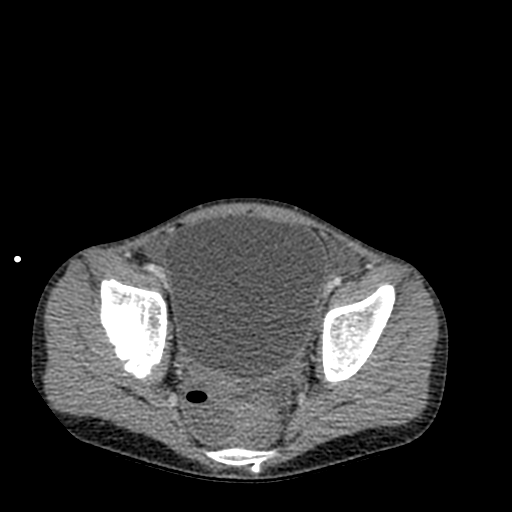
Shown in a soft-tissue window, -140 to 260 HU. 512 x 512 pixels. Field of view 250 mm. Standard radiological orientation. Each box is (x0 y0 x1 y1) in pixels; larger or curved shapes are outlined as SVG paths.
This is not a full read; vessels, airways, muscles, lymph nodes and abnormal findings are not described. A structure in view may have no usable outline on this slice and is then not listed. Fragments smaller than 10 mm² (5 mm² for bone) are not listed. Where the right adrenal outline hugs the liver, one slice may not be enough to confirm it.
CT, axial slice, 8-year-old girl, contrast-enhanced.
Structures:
- Bladder: outline M246 211L308 226L322 240L328 255L327 276L303 357L289 369L266 378L231 377L183 354L176 336L172 292L162 258L168 239L189 223L204 217Z
- Rectum: outline M198 379L216 383L293 379L298 382L299 391L292 413L271 443L259 447H209L190 435L180 415L174 390L175 384L181 380Z
- Bone: outline M111 279L124 285L156 292L165 304L166 334L162 354L143 378L124 368L127 360L116 355V347L109 340L101 323V284L104 280Z; outline M232 448H239L259 452L272 451L274 453L264 460H262L258 464L259 469L257 471H253L251 469L254 465L253 462L240 465L227 464L210 457L206 453L217 452Z; outline M381 285L393 287L394 301L371 353L359 369L348 378L329 381L323 371L322 361L323 324L327 314L337 307L360 302Z
- Body surface (skin): outline M235 197L272 199L297 206L404 260L425 278L443 310L448 354L439 408L430 425L417 438L386 453L301 477L235 483L179 475L99 451L78 439L55 414L38 389L31 369L34 316L42 292L55 271L86 248L131 236L199 204Z